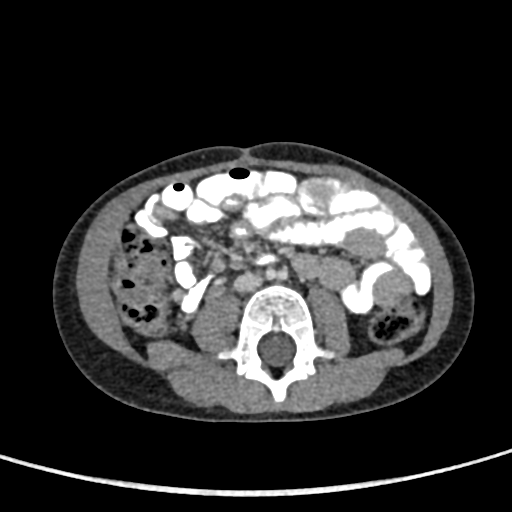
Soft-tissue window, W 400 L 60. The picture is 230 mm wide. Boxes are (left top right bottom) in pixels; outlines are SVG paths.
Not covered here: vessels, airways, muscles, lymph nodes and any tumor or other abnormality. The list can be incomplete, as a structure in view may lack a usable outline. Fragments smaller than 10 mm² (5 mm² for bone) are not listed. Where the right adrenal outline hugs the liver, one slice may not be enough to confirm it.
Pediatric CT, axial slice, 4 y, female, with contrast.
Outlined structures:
Large intestine: outline M127 222H132L154 239L166 240L170 247L169 327L161 337L147 336L126 326L120 319L108 286L113 266L114 239Z; (366 296 427 346)
Small intestine: outline M234 166L283 171L298 176H329L377 194L402 217L421 244L431 272L429 292L408 295L388 306L376 305L363 314L354 313L336 291L302 280L286 261L267 266L253 265V260L265 253L289 259L296 253L332 255L335 253L332 247L282 244L260 239L232 241L226 220L197 226L182 218L168 229L175 234L191 236L203 245L202 249L193 252L195 273L203 277L216 259L225 263V269L209 284L195 310L184 312L181 308L182 288L173 275L170 241L163 236L148 234L134 220V214L149 196L173 182H193Z
Bones: outline M271 286L288 288L302 298L311 319L316 347L332 354L330 357L316 356L312 360L315 371L305 379L292 381L286 387L281 401L274 399L266 384L247 378L244 373L239 374L238 362L233 357H219L221 353H230L238 346L240 327L248 302L257 292Z with a hole M282 330L293 337L297 349L294 367L281 379L274 381L260 368L256 345L267 331Z
Skin surface: outline M269 142L310 144L357 160L406 188L441 217L461 245L473 281V316L460 352L435 381L415 395L380 409L332 419L267 423L197 421L137 409L106 394L82 373L69 355L54 315V271L71 228L104 192L158 162L201 148Z